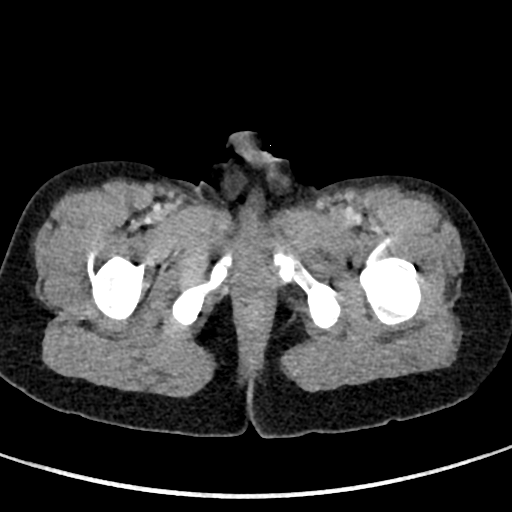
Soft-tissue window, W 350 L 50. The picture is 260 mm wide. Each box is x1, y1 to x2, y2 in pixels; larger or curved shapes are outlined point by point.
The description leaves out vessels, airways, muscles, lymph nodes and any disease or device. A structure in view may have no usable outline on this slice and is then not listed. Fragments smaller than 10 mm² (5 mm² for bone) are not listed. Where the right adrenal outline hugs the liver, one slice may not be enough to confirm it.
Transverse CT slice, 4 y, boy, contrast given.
Anatomy:
The right proximal femur is at outline [92, 252, 117, 254, 131, 264, 143, 269, 139, 299, 134, 310, 127, 317, 123, 319, 112, 318, 103, 313, 96, 305, 87, 268, 87, 258]. Gonads (testes) at x1=221 y1=169 x2=248 y2=200; x1=267 y1=170 x2=292 y2=195. Left proximal femur: outline [385, 238, 389, 238, 391, 244, 376, 259, 396, 257, 408, 261, 415, 269, 415, 282, 420, 293, 420, 300, 414, 314, 410, 318, 394, 324, 385, 324, 378, 318, 360, 281, 360, 274, 369, 255]. The other bones are at outline [226, 256, 229, 256, 231, 259, 230, 264, 226, 267, 226, 275, 217, 286, 210, 289, 203, 296, 201, 307, 195, 319, 188, 324, 179, 322, 173, 315, 173, 306, 175, 302, 186, 290, 207, 283, 211, 278, 214, 267]; outline [278, 253, 289, 256, 296, 262, 293, 270, 297, 274, 300, 274, 303, 269, 315, 281, 327, 286, 335, 293, 334, 297, 340, 311, 336, 320, 330, 326, 324, 328, 317, 325, 310, 312, 307, 292, 293, 277, 288, 281, 285, 281, 281, 277, 279, 273, 281, 267, 274, 262, 274, 257]. Outer skin contour: outline [242, 130, 257, 134, 275, 154, 317, 182, 398, 173, 429, 180, 457, 197, 477, 222, 498, 263, 510, 278, 510, 365, 471, 397, 418, 419, 354, 433, 317, 434, 282, 440, 262, 437, 253, 428, 242, 436, 206, 438, 117, 427, 56, 411, 2, 383, 1, 253, 25, 206, 40, 186, 68, 167, 99, 160, 137, 161, 177, 177, 196, 178, 224, 156, 232, 136].